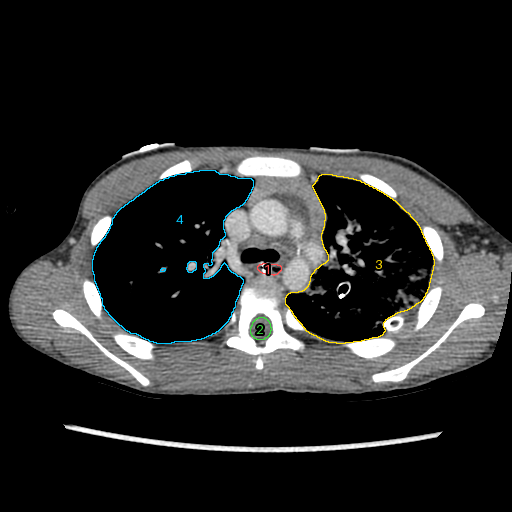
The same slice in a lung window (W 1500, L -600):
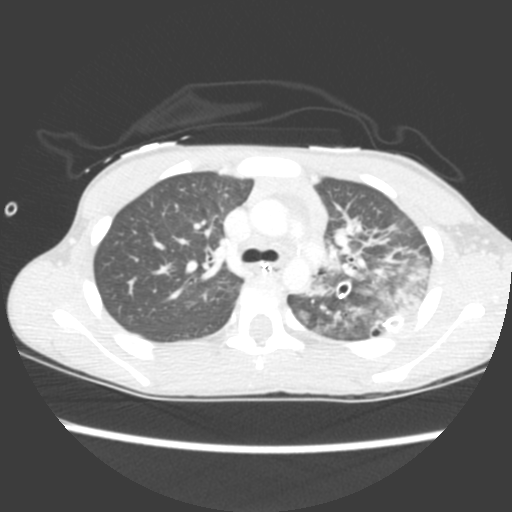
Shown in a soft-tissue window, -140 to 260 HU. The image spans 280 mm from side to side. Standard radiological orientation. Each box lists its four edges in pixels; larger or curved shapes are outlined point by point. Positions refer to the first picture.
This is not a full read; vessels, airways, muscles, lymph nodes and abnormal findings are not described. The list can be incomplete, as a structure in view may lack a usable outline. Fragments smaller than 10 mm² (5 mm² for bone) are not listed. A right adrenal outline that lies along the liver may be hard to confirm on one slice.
CT, axial slice, boy aged 7, contrast-enhanced.
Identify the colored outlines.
1: esophagus
2: spinal canal
3: left lung
4: right lung
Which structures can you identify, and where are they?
The right lung is at outline (199, 170) (215, 170) (220, 174) (253, 180) (245, 202) (223, 221) (225, 236) (212, 253) (212, 264) (203, 265) (204, 278) (212, 276) (224, 262) (243, 279) (243, 283) (231, 316) (218, 331) (191, 341) (156, 343) (125, 330) (104, 309) (94, 281) (92, 259) (112, 218) (121, 207) (159, 180) with a hole (190, 261) (196, 263) (191, 272) (186, 268); 58.7 cm². Thymus at outline (259, 178) (295, 178) (305, 180) (313, 189) (325, 211) (325, 225) (322, 228) (313, 228) (304, 200) (299, 195) (292, 193) (270, 193) (249, 207) (247, 205) (249, 198) (256, 181); 4.8 cm². Spinal canal at left=250, top=317, right=271, bottom=339. Esophagus: left=257, top=263, right=281, bottom=275. The left lung is at outline (321, 174) (360, 180) (395, 200) (417, 222) (433, 255) (433, 270) (423, 299) (386, 319) (383, 323) (385, 331) (378, 337) (345, 343) (325, 341) (306, 331) (285, 304) (286, 295) (303, 290) (314, 270) (328, 259) (321, 240) (325, 214) (312, 187); 48.2 cm². Bones at outline (57, 309) (62, 309) (74, 317) (99, 344) (117, 358) (139, 372) (148, 380) (148, 383) (146, 385) (143, 385) (128, 370) (107, 356) (86, 335) (79, 330) (72, 327) (61, 326) (53, 317) (53, 313); left=83, top=282, right=101, bottom=316; left=91, top=217, right=110, bottom=244; left=115, top=334, right=151, bottom=358; left=161, top=160, right=191, bottom=177; outline (247, 289) (251, 289) (257, 298) (267, 298) (275, 302) (273, 308) (281, 316) (284, 331) (300, 342) (302, 344) (301, 347) (298, 349) (278, 348) (271, 352) (260, 351) (256, 354) (250, 354) (227, 344) (229, 338) (241, 336) (238, 328) (240, 310) (242, 308) (240, 301) (243, 293) with a hole (259, 312) (269, 317) (273, 328) (273, 333) (266, 341) (266, 346) (261, 350) (255, 346) (254, 341) (248, 335) (249, 323); left=238, top=157, right=299, bottom=176; left=256, top=359, right=263, bottom=369; left=285, top=310, right=301, bottom=329; left=350, top=341, right=392, bottom=358; left=362, top=175, right=395, bottom=196; outline (470, 303) (480, 304) (484, 309) (483, 315) (478, 318) (468, 318) (458, 324) (438, 347) (411, 367) (403, 379) (399, 381) (374, 381) (372, 377) (375, 374) (394, 370) (401, 367) (418, 358) (426, 352) (443, 336) (458, 318) (463, 309); outline (436, 288) (440, 290) (438, 304) (431, 317) (422, 327) (418, 328) (417, 324) (419, 320) (420, 306) (430, 291); outline (427, 227) (433, 229) (440, 238) (443, 249) (443, 255) (440, 259) (438, 259) (432, 251) (423, 233) (424, 229). The skin surface is at outline (158, 143) (359, 149) (400, 156) (420, 165) (510, 238) (510, 301) (493, 349) (474, 367) (436, 381) (408, 389) (358, 395) (282, 392) (152, 394) (74, 369) (40, 353) (17, 334) (10, 319) (9, 298) (16, 279) (31, 262) (65, 236) (84, 193) (101, 172) (126, 154).